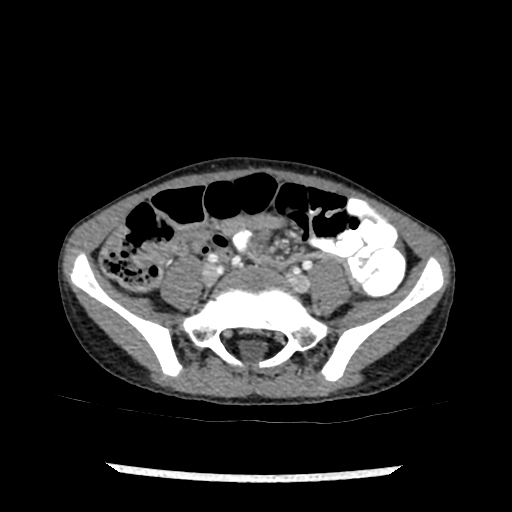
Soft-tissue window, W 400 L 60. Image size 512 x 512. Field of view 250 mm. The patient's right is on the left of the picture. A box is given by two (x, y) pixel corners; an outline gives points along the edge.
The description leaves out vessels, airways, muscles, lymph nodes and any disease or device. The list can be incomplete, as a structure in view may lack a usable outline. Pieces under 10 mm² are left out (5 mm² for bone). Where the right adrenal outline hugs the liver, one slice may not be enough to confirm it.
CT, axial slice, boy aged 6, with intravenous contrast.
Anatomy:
Small intestine at outline (253, 171) (353, 196) (378, 211) (400, 237) (406, 253) (405, 271) (397, 288) (387, 295) (370, 295) (362, 288) (343, 255) (305, 245) (297, 229) (291, 225) (259, 229) (250, 238) (246, 252) (236, 253) (228, 263) (214, 252) (206, 255) (193, 252) (177, 254) (179, 231) (199, 228) (208, 220) (204, 200) (208, 185) (214, 180). The large intestine is at outline (198, 183) (206, 185) (202, 199) (207, 219) (191, 228) (173, 225) (178, 241) (163, 265) (160, 282) (154, 290) (134, 293) (101, 270) (98, 257) (102, 246) (135, 203) (144, 200) (150, 204) (151, 194) (164, 188); outline (261, 231) (270, 231) (272, 233) (272, 236) (265, 244) (265, 249) (267, 254) (273, 260) (281, 261) (298, 253) (328, 252) (335, 254) (344, 259) (351, 275) (364, 292) (362, 294) (357, 293) (352, 289) (344, 268) (334, 259) (308, 258) (291, 264) (285, 270) (275, 269) (251, 260) (248, 257) (248, 248) (253, 237). Skeleton: outline (80, 254) (86, 257) (98, 285) (112, 300) (132, 314) (156, 323) (168, 330) (175, 357) (181, 366) (176, 375) (172, 376) (163, 372) (151, 346) (134, 326) (116, 311) (78, 287) (71, 280) (70, 275) (74, 262); outline (232, 290) (252, 294) (271, 290) (284, 292) (326, 327) (325, 335) (314, 345) (294, 351) (282, 362) (261, 367) (260, 362) (272, 358) (283, 349) (288, 337) (274, 329) (242, 326) (226, 328) (219, 333) (219, 340) (226, 351) (241, 364) (230, 363) (210, 347) (197, 345) (183, 324) (210, 301); outline (430, 258) (433, 258) (441, 269) (443, 278) (441, 286) (421, 301) (374, 330) (351, 355) (342, 375) (334, 381) (326, 379) (322, 370) (331, 357) (342, 334) (346, 330) (377, 319) (397, 306) (413, 289). Outer skin contour at outline (231, 157) (296, 162) (328, 170) (370, 190) (425, 223) (444, 239) (453, 258) (455, 273) (451, 309) (437, 347) (413, 374) (389, 389) (362, 397) (305, 405) (230, 406) (144, 389) (113, 375) (85, 351) (67, 319) (58, 282) (60, 250) (69, 231) (102, 206) (176, 170) (207, 160).